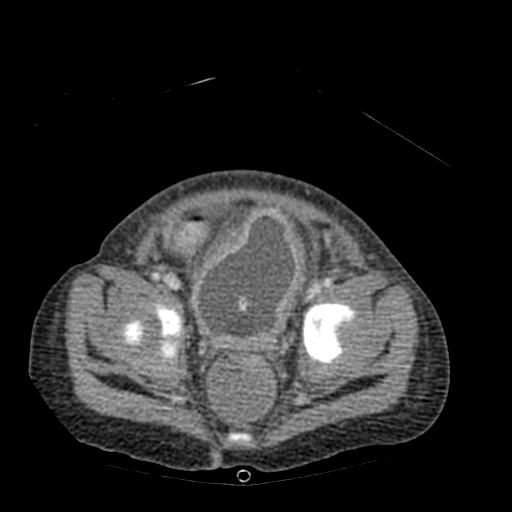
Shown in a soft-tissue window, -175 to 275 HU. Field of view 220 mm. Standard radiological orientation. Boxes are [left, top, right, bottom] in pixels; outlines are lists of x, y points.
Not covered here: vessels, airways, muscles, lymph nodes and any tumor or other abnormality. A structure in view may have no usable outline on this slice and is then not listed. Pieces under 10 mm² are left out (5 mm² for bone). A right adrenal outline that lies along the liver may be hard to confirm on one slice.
Transverse CT slice, boy aged 2, with intravenous and oral contrast.
On this slice:
[{"structure": "large bowel", "location": ["[169, 208, 213, 262]"], "area": "area 3.2 cm²"},
{"structure": "bladder", "location": ["outline 261,206 277,209 293,231 302,257 301,280 285,309 282,327 269,342 260,347 219,345 206,335 198,322 192,306 192,290 203,270 237,235 254,210"], "area": "area 20.0 cm²"},
{"structure": "rectum", "location": ["outline 229,350 250,352 263,357 277,383 275,400 270,409 250,422 236,422 219,416 213,410 208,398 206,375 213,363"], "area": "area 7.7 cm²"},
{"structure": "head of the right femur", "location": ["[123, 319, 142, 344]"]},
{"structure": "remaining bones", "location": ["[157, 307, 180, 335]", "[162, 343, 174, 356]", "[231, 434, 250, 441]", "[303, 303, 353, 362]"]},
{"structure": "body surface (skin)", "location": ["outline 242,168 292,176 339,199 378,235 433,305 447,343 449,383 441,411 417,437 398,444 349,451 281,472 181,471 132,459 84,442 62,422 41,394 30,370 30,338 40,304 54,283 90,256 122,219 158,191 197,174"]}]